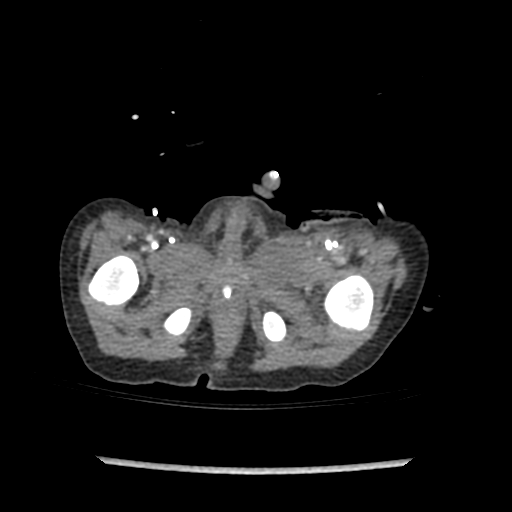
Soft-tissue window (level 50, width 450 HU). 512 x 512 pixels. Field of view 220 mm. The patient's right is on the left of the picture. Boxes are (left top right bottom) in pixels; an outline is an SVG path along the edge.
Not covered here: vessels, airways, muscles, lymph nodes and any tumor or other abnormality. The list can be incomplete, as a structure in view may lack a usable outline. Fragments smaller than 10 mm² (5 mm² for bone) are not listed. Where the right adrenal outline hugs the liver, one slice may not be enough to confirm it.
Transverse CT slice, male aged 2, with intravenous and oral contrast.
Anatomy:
The right proximal femur is at outline M119 255L128 256L134 262L139 274V286L124 302L118 305H106L97 301L91 295L89 285L99 267L111 258Z. The left proximal femur is at outline M351 275H359L364 278L368 282L373 295V305L369 320L366 326L361 330L348 329L335 323L327 314L322 301V296L333 285Z. Other bones: (164 308 190 335); outline M267 312H274L281 318L284 323L285 334L279 341H272L266 336L264 332L263 319L264 315Z. Skin surface at outline M261 185L269 186V205L284 215L291 228H297L308 220L321 221L333 216L359 214L371 222L385 216L397 218L419 231L427 246V275L413 300L409 318L381 356L348 383L335 386L310 384L289 391L211 389L206 375L192 386L161 382L120 383L92 371L74 344L60 295V248L74 216L91 202L117 198L163 220L170 218L187 223L207 203Z.